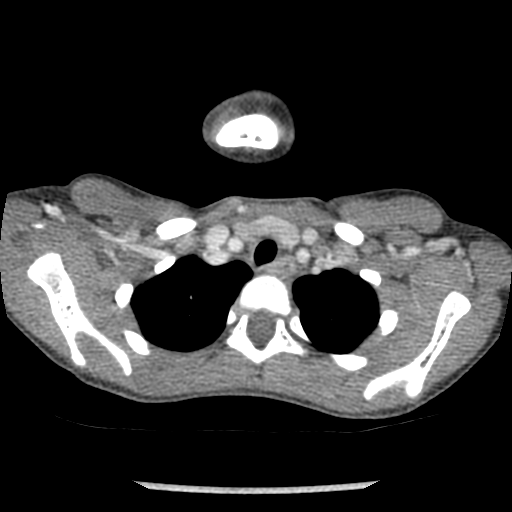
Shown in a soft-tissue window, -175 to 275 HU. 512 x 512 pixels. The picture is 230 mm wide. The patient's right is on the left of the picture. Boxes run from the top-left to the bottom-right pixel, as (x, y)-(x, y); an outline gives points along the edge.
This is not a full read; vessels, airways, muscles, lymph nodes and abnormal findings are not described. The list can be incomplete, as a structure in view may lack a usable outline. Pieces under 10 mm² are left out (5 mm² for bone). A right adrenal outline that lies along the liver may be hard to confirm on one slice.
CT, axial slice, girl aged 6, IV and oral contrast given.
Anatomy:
Right lung: outline (190, 256) (213, 268) (242, 262) (251, 271) (251, 276) (241, 285) (227, 309) (223, 328) (211, 342) (195, 349) (170, 349) (154, 343) (144, 334) (132, 306) (132, 297) (142, 285); 15.1 cm². Spinal canal: (247, 311)-(274, 346). Esophagus at (262, 258)-(297, 277); 1.1 cm². The left lung is at outline (335, 269) (345, 270) (360, 278) (373, 291) (377, 302) (377, 322) (373, 328) (354, 347) (343, 353) (324, 351) (312, 342) (304, 329) (300, 319) (301, 311) (294, 298) (294, 283) (299, 278) (318, 276); 10.8 cm². The bones are at outline (51, 252) (59, 254) (63, 269) (71, 281) (77, 304) (84, 317) (96, 331) (127, 356) (131, 368) (128, 375) (108, 348) (96, 337) (83, 330) (75, 333) (74, 341) (85, 363) (79, 365) (72, 359) (70, 348) (52, 314) (44, 289) (35, 284) (27, 273) (29, 267) (38, 258); (115, 284)-(133, 307); (125, 331)-(148, 355); (154, 256)-(174, 273); (157, 218)-(194, 239); (218, 116)-(275, 147); outline (244, 314) (247, 316) (245, 330) (246, 336) (257, 350) (261, 351) (266, 347) (274, 336) (277, 321) (280, 319) (283, 321) (284, 328) (288, 334) (301, 347) (303, 352) (300, 354) (279, 351) (262, 360) (254, 361) (239, 350) (231, 347) (227, 341) (232, 335) (232, 332) (240, 318); (228, 312)-(234, 321); (240, 276)-(290, 315); (290, 316)-(307, 339); (335, 223)-(363, 244); (335, 354)-(365, 370); (360, 269)-(380, 285); outline (452, 292) (457, 292) (464, 296) (470, 303) (470, 308) (453, 325) (446, 344) (425, 376) (421, 390) (414, 396) (408, 395) (406, 391) (408, 381) (402, 379) (383, 387) (367, 399) (364, 396) (364, 391) (371, 381) (410, 364) (427, 347) (433, 336) (440, 307); (379, 310)-(397, 335). Skin surface at outline (88, 174) (109, 176) (189, 204) (206, 204) (231, 196) (325, 198) (388, 188) (420, 192) (454, 217) (510, 242) (510, 303) (493, 343) (468, 371) (430, 401) (395, 417) (346, 419) (282, 401) (247, 396) (204, 397) (165, 403) (128, 399) (96, 388) (55, 363) (17, 328) (1, 304) (3, 205) (20, 190) (58, 184); outline (251, 89) (265, 90) (278, 97) (289, 110) (294, 126) (289, 148) (279, 157) (259, 163) (241, 162) (222, 155) (209, 144) (204, 134) (206, 119) (217, 105).